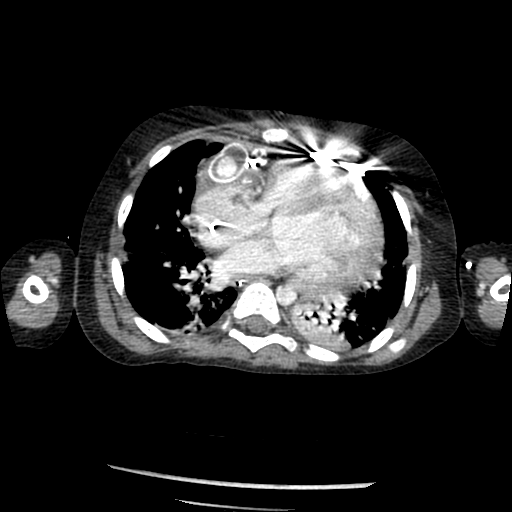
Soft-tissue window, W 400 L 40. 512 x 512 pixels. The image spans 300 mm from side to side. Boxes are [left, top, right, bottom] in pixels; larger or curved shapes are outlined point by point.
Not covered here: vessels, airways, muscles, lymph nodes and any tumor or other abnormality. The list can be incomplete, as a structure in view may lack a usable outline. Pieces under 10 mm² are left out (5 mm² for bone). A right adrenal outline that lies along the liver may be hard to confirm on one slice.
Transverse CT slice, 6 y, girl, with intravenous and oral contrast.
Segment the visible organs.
Right lung: outline 196,139 217,143 219,149 200,163 190,210 184,219 189,234 204,252 197,267 184,275 188,281 185,288 190,292 197,285 205,292 214,293 231,287 236,291 236,297 213,323 206,324 195,318 179,327 168,328 142,317 126,295 122,271 123,229 136,190 147,171 177,147. The heart is at outline 286,158 323,162 358,181 371,194 381,218 383,247 377,268 359,285 339,293 311,293 270,277 228,269 198,240 193,226 193,207 199,193 216,182. Esophagus at [231, 275, 251, 288]. The vertebral canal is at [244, 314, 268, 334]. The left lung is at outline 372,173 379,174 387,185 406,233 405,283 402,300 395,315 372,338 354,345 342,329 342,324 353,316 348,303 355,294 376,285 383,263 383,225 376,202 364,181 364,177. Bone: [22, 275, 48, 303]; [111, 258, 123, 294]; [118, 196, 132, 225]; outline 137,317 156,327 167,339 167,341 157,341 144,333 135,322 134,319; [150, 146, 170, 165]; outline 232,329 235,329 246,336 262,338 276,333 285,338 291,338 295,342 295,347 292,350 290,350 286,346 274,342 269,343 255,351 252,351 247,346 229,334 230,330; [234, 282, 279, 323]; [264, 131, 286, 141]; [307, 344, 337, 361]; outline 387,328 392,329 392,333 389,339 376,350 369,351 368,350 374,338; [390, 340, 404, 351]; outline 394,192 396,192 403,199 407,206 410,216 410,232 404,225 394,199; [404, 264, 416, 305]; [490, 275, 510, 301]. Body surface (skin) at outline 194,104 251,111 278,110 310,117 351,120 396,134 411,144 427,161 439,183 457,239 466,246 483,242 511,245 510,303 497,334 489,341 482,341 466,331 458,331 413,361 363,375 252,373 186,362 127,365 101,353 78,327 69,327 43,347 21,344 12,332 1,299 1,266 23,246 35,240 53,238 67,243 74,240 110,161 128,135 156,114.